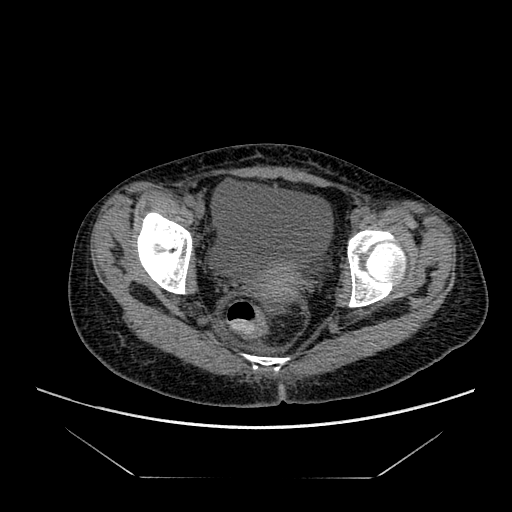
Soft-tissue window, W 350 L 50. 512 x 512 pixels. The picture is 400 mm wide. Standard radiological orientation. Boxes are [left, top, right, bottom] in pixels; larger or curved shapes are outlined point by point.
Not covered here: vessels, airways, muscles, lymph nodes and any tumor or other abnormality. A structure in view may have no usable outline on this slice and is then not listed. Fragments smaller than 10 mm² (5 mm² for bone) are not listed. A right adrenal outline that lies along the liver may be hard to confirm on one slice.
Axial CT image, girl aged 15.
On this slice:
The rectum is at [224, 298, 267, 339]. Uterus and cervix: [254, 263, 300, 306]. Left femoral head: [366, 243, 406, 283]. The other bones are at outline 150,213 159,214 178,224 191,237 191,252 183,293 175,293 162,287 150,276 140,261 138,237 143,221; outline 247,355 262,358 286,359 281,363 271,363 266,365 258,361 251,360 246,356; outline 364,230 388,232 392,236 391,239 386,242 379,244 373,243 368,249 371,252 368,255 366,253 361,253 358,256 357,261 358,267 362,271 366,270 376,280 392,285 389,292 381,299 366,305 352,307 350,305 352,277 348,258 348,245 355,235. Skin surface: outline 242,144 289,144 329,154 417,194 451,217 469,237 485,280 487,311 477,332 441,360 392,387 327,403 281,403 271,407 200,405 161,395 112,372 83,343 70,312 68,279 74,243 82,221 103,196 139,172 200,152.